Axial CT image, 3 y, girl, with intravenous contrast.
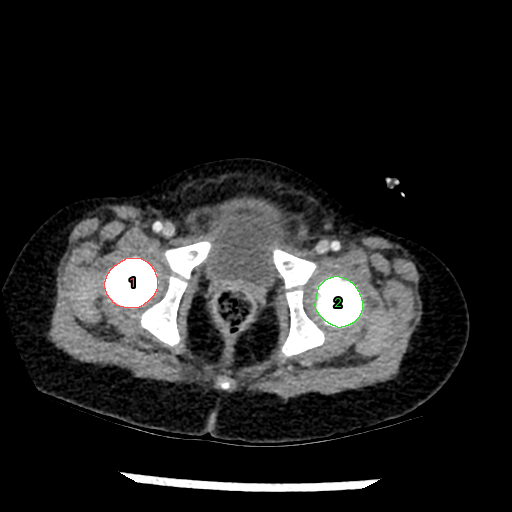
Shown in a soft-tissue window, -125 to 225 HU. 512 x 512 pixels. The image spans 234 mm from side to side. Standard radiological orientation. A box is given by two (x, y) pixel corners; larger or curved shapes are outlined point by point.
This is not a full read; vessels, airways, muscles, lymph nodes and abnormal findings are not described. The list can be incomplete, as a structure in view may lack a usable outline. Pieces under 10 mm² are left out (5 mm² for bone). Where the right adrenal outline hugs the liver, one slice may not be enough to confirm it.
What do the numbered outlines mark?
1: right femoral head
2: left femoral head
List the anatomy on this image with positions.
Right femoral head: (104, 258)-(157, 307)
Urinary bladder: outline (234, 214) (253, 216) (283, 228) (281, 239) (272, 253) (274, 281) (268, 290) (238, 281) (212, 279) (207, 275) (207, 263) (214, 244) (224, 222)
Rectum: (210, 285)-(257, 338)
Left femoral head: (314, 276)-(362, 327)
Other bones: outline (171, 277) (177, 278) (186, 283) (185, 289) (179, 299) (176, 312) (176, 327) (179, 340) (173, 345) (162, 341) (141, 324) (142, 315) (164, 298) (168, 290); outline (204, 241) (208, 242) (210, 245) (207, 255) (200, 263) (191, 269) (188, 278) (184, 277) (171, 268) (165, 255) (167, 251); (274, 250)-(315, 288); outline (297, 290) (302, 292) (302, 307) (304, 313) (322, 332) (324, 340) (320, 345) (315, 347) (297, 354) (286, 355) (282, 348) (289, 335) (291, 323) (290, 307) (286, 294) (288, 292)
Skin surface: outline (230, 158) (267, 160) (298, 172) (360, 218) (415, 242) (447, 267) (465, 300) (468, 336) (457, 367) (429, 400) (395, 419) (322, 441) (257, 446) (137, 429) (63, 404) (37, 385) (20, 353) (1, 300) (1, 285) (34, 232) (53, 214) (74, 202) (133, 194) (192, 166)